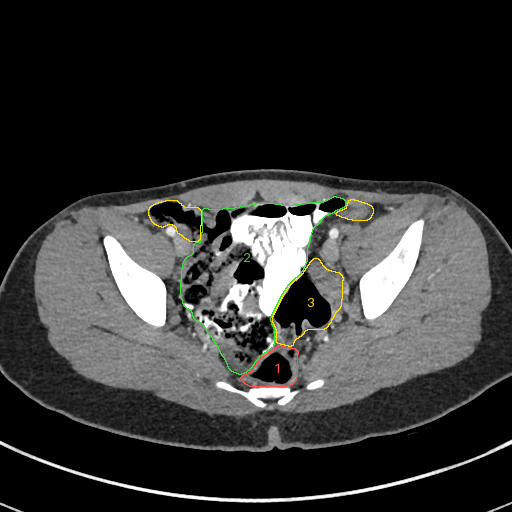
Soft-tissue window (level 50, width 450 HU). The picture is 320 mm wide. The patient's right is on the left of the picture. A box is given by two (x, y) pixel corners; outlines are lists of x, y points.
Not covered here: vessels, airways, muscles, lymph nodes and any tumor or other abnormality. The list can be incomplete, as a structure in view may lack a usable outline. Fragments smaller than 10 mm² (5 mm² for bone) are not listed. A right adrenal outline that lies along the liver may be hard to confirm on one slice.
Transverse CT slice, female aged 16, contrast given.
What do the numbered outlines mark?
1: rectum
2: small intestine
3: large intestine
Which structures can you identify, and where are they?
- Large intestine: (148, 200)-(201, 241); outline (313, 258) (318, 258) (327, 269) (342, 275) (341, 306) (326, 328) (306, 330) (291, 346) (277, 343) (272, 316) (289, 285); (335, 199)-(373, 220)
- Small intestine: outline (333, 196) (343, 198) (345, 206) (326, 215) (313, 228) (305, 266) (287, 286) (271, 315) (275, 338) (273, 347) (246, 372) (238, 374) (231, 371) (204, 326) (183, 305) (180, 294) (182, 263) (193, 252) (193, 244) (201, 239) (202, 209) (256, 203) (295, 205) (322, 202)
- Rectum: (240, 345)-(298, 386)
- Skeleton: outline (106, 236) (113, 237) (133, 261) (155, 274) (163, 282) (166, 290) (166, 313) (163, 325) (154, 326) (143, 320) (121, 294) (112, 274) (104, 245); outline (218, 382) (224, 382) (236, 390) (242, 392) (248, 392) (252, 388) (277, 387) (288, 388) (291, 392) (296, 393) (288, 402) (282, 405) (278, 403) (278, 401) (283, 397) (282, 395) (275, 397) (258, 397) (257, 399) (264, 404) (263, 407) (260, 407) (240, 393) (219, 387) (217, 385); (307, 379)-(323, 389); outline (418, 220) (423, 221) (421, 242) (410, 276) (387, 309) (377, 317) (368, 319) (364, 315) (362, 307) (359, 287) (361, 278) (390, 254) (406, 230)
- Outer skin contour: outline (255, 169) (301, 170) (363, 180) (428, 181) (446, 186) (471, 202) (511, 246) (510, 378) (435, 421) (394, 435) (325, 449) (206, 451) (150, 443) (83, 425) (41, 406) (1, 376) (1, 276) (25, 241) (46, 221) (70, 204) (95, 194) (152, 188) (207, 174)